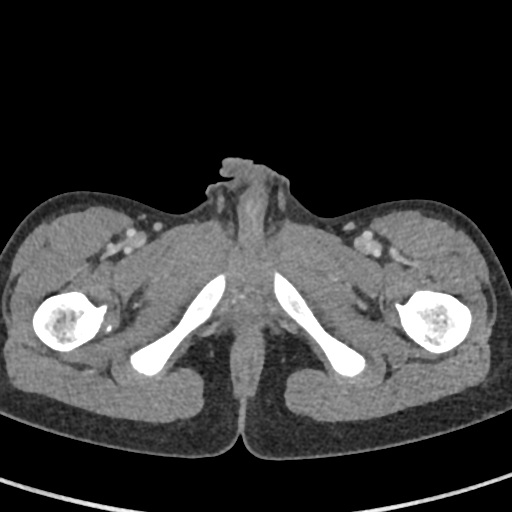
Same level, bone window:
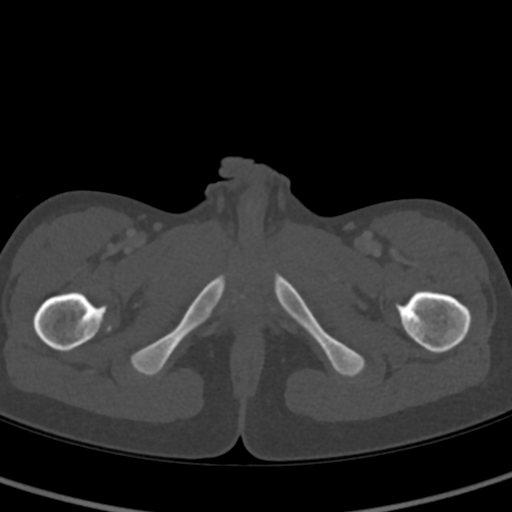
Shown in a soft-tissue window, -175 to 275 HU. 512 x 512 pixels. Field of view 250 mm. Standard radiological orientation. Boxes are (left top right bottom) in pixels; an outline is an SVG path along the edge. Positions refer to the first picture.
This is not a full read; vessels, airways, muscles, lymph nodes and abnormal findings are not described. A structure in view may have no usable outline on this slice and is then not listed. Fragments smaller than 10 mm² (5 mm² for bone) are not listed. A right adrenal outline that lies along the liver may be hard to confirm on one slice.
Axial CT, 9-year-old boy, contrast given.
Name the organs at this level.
Right proximal femur and left proximal femur.
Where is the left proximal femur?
Outline M416 290L449 294L470 310L469 331L457 346L443 353H432L417 344L404 331L395 304H404Z.
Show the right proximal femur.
Outline M70 291L83 293L97 307L105 306L106 315L100 330L94 337L71 351L58 352L49 348L36 336L32 328V316L39 305L50 296Z; (105 324 112 333).
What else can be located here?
Other bones: outline M219 275L224 276V288L209 316L179 342L158 372L153 375H146L135 369L130 360L131 356L172 331L197 295L209 282Z; outline M276 273L294 287L326 333L363 358L364 366L359 373L353 376H346L337 372L316 340L282 307L274 291Z
Skin surface: outline M238 158L263 164L279 173L295 195L319 214L338 215L396 200H431L450 206L469 218L510 275V412L398 447L297 460L263 459L242 448L204 458L143 455L68 439L1 417L0 252L1 245L22 220L46 200L68 192H103L161 210H186L202 198L222 167Z